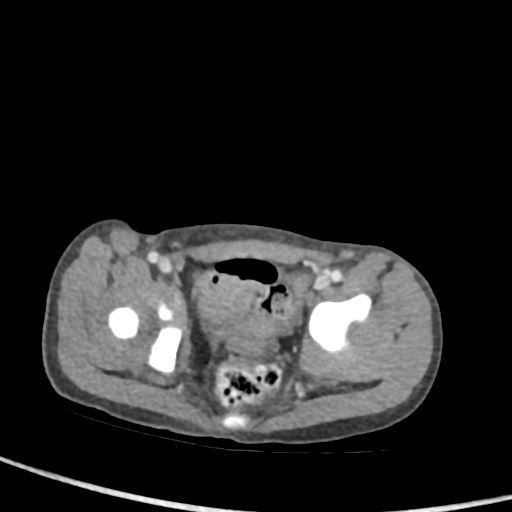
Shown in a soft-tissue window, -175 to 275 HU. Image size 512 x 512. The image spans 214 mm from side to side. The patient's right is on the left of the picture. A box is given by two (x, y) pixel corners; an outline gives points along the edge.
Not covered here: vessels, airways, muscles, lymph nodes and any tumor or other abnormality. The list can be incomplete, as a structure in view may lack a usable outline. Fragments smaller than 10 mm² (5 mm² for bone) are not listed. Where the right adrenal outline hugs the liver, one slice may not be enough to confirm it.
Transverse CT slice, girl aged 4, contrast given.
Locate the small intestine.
Outline (234, 257) (262, 258) (283, 267) (279, 280) (264, 285) (253, 299) (252, 312) (258, 320) (269, 324) (300, 320) (288, 333) (230, 336) (214, 349) (198, 322) (191, 297) (191, 280) (198, 268).
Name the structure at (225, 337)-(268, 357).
Uterus and cervix.
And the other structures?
- Large intestine: (253, 271)-(314, 322); (253, 361)-(283, 397)
- Rectum: (212, 356)-(267, 410)
- Right femoral head: (108, 307)-(138, 339)
- Other bones: (149, 326)-(181, 372); (158, 304)-(172, 320); (224, 416)-(244, 425); (309, 294)-(370, 352)
- Skin surface: outline (103, 220) (127, 223) (145, 235) (196, 224) (260, 225) (321, 239) (378, 246) (397, 254) (422, 275) (439, 308) (442, 348) (431, 387) (412, 412) (388, 427) (314, 445) (241, 444) (179, 435) (122, 421) (66, 399) (51, 384) (42, 358) (41, 334) (48, 287) (54, 269) (71, 241) (87, 227)